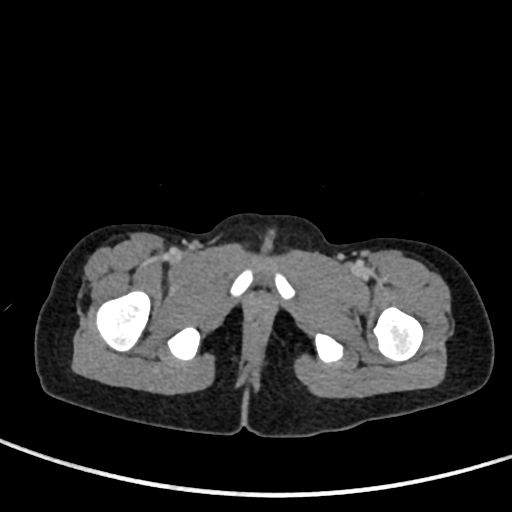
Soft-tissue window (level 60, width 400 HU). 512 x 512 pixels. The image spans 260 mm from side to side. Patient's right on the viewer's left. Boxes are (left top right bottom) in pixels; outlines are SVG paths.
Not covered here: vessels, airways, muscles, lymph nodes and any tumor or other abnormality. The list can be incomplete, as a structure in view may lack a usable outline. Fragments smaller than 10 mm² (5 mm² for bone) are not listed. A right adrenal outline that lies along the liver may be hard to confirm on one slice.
Transverse CT slice, 4 y, girl, contrast given.
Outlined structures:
| Label | Position |
|---|---|
| Rectum | (251 317 261 327) |
| Upper right femur | (97 291 150 350) |
| Upper left femur | (373 307 422 360) |
| Remaining bones | (168 327 199 360); (231 270 252 295); (275 274 294 298); (315 334 342 362) |
| Body surface (skin) | outline M242 213L285 214L303 218L337 242L402 238L431 244L447 252L471 278L491 325L493 365L484 384L465 397L437 407L374 421L347 431L294 439H272L247 433L203 435L151 427L76 407L44 390L34 360L36 320L60 264L83 237L99 228L125 223L201 231Z |